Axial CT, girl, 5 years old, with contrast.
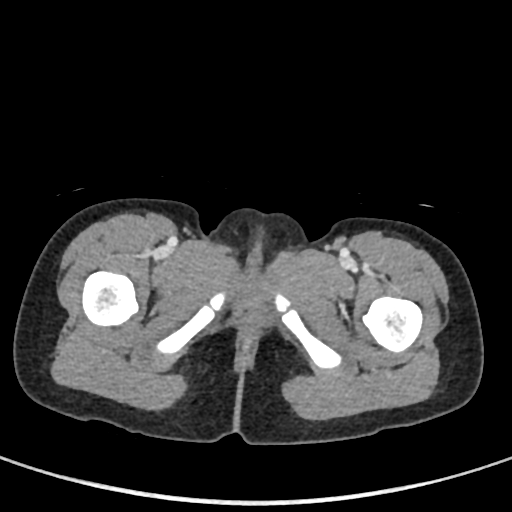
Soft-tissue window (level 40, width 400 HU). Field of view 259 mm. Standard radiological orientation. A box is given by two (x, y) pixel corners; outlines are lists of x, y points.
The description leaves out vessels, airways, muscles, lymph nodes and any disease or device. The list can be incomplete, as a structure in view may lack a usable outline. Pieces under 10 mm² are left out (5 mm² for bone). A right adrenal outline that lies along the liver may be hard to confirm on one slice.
Anatomy:
Upper right femur: outline (97, 271) (116, 272) (127, 276) (132, 281) (138, 310) (126, 321) (117, 325) (99, 325) (93, 323) (85, 314) (82, 306) (83, 286) (86, 278)
Upper left femur: (362, 297)-(422, 352)
Remaining bones: outline (218, 294) (220, 294) (223, 297) (221, 305) (214, 311) (211, 319) (201, 329) (176, 351) (165, 352) (159, 349) (158, 346) (164, 339) (184, 326) (202, 308) (208, 306) (211, 300); outline (278, 296) (282, 296) (288, 302) (286, 309) (288, 311) (293, 310) (296, 312) (303, 326) (312, 336) (337, 354) (339, 357) (339, 362) (336, 365) (332, 367) (321, 367) (314, 362) (299, 338) (283, 321) (282, 318) (284, 312) (278, 308) (276, 303) (276, 299)
Body surface (skin): outline (121, 198) (181, 202) (207, 223) (248, 208) (287, 215) (312, 234) (319, 234) (342, 220) (354, 217) (397, 220) (425, 230) (455, 254) (473, 290) (483, 338) (483, 367) (475, 392) (457, 411) (425, 425) (384, 431) (350, 443) (310, 447) (253, 445) (232, 438) (209, 443) (171, 442) (103, 423) (73, 421) (51, 413) (29, 397) (16, 375) (14, 332) (22, 297) (39, 255) (58, 228) (88, 206)